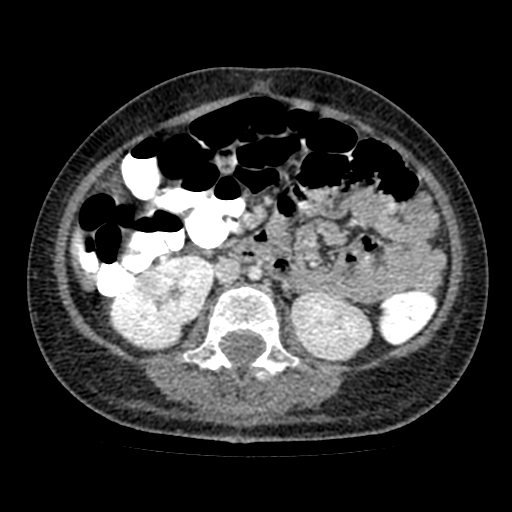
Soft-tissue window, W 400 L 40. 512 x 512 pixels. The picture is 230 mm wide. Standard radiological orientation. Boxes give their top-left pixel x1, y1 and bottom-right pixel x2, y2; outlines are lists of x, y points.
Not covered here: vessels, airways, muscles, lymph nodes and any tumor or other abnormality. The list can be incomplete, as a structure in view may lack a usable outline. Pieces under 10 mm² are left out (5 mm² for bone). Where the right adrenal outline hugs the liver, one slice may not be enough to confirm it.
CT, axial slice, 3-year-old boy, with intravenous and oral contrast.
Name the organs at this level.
Liver, small intestine, large intestine, right kidney and left kidney.
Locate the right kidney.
Outline [186, 255, 202, 257, 213, 271, 213, 282, 201, 309, 171, 346, 145, 350, 133, 345, 115, 330, 110, 321, 113, 302, 148, 269].
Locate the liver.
Outline [74, 232, 76, 233, 77, 238, 77, 254, 79, 265, 83, 271, 88, 272, 94, 279, 94, 287, 89, 291, 85, 291, 80, 286, 70, 259, 69, 245].
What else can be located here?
Small intestine: outline [254, 94, 281, 98, 291, 104, 300, 103, 329, 113, 401, 151, 423, 181, 439, 218, 439, 230, 433, 241, 446, 255, 447, 265, 443, 281, 434, 290, 397, 290, 371, 304, 359, 303, 325, 289, 301, 291, 289, 298, 261, 261, 245, 263, 220, 249, 230, 235, 226, 218, 240, 218, 247, 204, 242, 197, 222, 200, 211, 190, 195, 191, 180, 187, 180, 182, 204, 162, 202, 145, 188, 132, 188, 124, 215, 106]
Large intestine: outline [177, 133, 192, 136, 203, 154, 200, 166, 177, 179, 177, 186, 190, 192, 209, 191, 221, 201, 240, 198, 245, 207, 238, 217, 225, 214, 221, 217, 229, 232, 217, 246, 200, 247, 186, 232, 180, 249, 155, 257, 119, 294, 106, 296, 98, 290, 95, 276, 81, 264, 77, 229, 80, 204, 140, 140, 151, 136, 161, 144]; x1=378 y1=291 x2=436 y2=345
Left kidney: outline [310, 291, 329, 292, 360, 309, 372, 325, 373, 335, 369, 343, 345, 360, 323, 359, 307, 351, 296, 335, 290, 310, 297, 297]
Skeleton: outline [241, 287, 257, 290, 269, 298, 275, 310, 279, 343, 286, 353, 297, 360, 294, 366, 285, 366, 274, 373, 264, 367, 254, 366, 252, 364, 266, 350, 266, 342, 259, 333, 249, 328, 229, 330, 220, 337, 217, 345, 230, 363, 229, 367, 224, 365, 216, 369, 202, 367, 185, 357, 186, 351, 196, 350, 205, 342, 210, 319, 220, 297, 229, 290]
Outer skin contour: outline [215, 67, 312, 68, 354, 80, 381, 94, 411, 116, 441, 146, 460, 173, 475, 204, 485, 239, 488, 266, 485, 317, 474, 353, 458, 381, 435, 406, 413, 421, 376, 435, 325, 441, 233, 444, 161, 435, 126, 427, 95, 412, 73, 396, 46, 363, 30, 320, 27, 265, 36, 220, 50, 187, 80, 144, 121, 106, 170, 78]